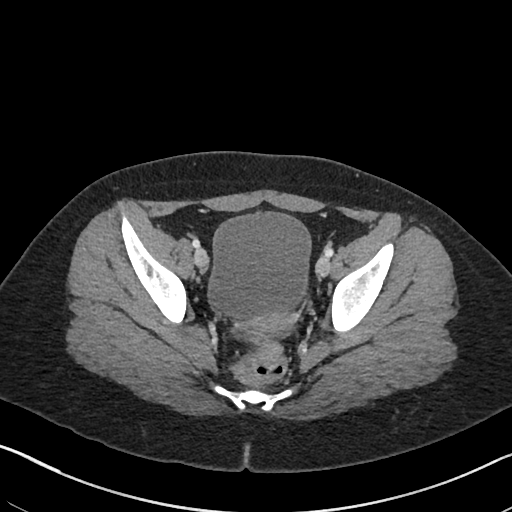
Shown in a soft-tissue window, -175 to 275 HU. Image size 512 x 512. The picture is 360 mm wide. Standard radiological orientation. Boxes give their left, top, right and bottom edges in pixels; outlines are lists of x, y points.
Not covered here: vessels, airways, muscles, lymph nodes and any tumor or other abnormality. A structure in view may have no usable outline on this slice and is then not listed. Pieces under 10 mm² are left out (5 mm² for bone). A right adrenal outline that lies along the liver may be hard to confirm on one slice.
Axial CT image, female aged 9, contrast given.
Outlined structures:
| Label | Position |
|---|---|
| Urinary bladder | outline (261, 211) (288, 214) (307, 229) (311, 250) (306, 292) (295, 309) (250, 319) (233, 318) (213, 307) (207, 299) (214, 269) (214, 234) (226, 220) |
| Rectum | left=231, top=326, right=288, bottom=386 |
| Uterus and cervix | outline (279, 313) (290, 313) (293, 316) (293, 327) (288, 335) (283, 338) (278, 339) (266, 337) (266, 330) (260, 324) (251, 325) (244, 331) (238, 328) (239, 323) (242, 321) (252, 320) (262, 316) |
| Bones | outline (124, 217) (148, 253) (158, 263) (172, 272) (183, 285) (186, 307) (181, 321) (173, 322) (162, 313) (137, 276) (122, 235) (122, 221); outline (217, 386) (230, 392) (236, 398) (239, 394) (251, 390) (260, 392) (271, 397) (274, 397) (286, 390) (290, 390) (291, 392) (285, 397) (276, 400) (272, 406) (267, 410) (263, 408) (263, 406) (266, 403) (263, 400) (252, 403) (245, 399) (242, 399) (241, 402) (244, 406) (240, 408) (228, 396) (219, 393) (215, 389); outline (387, 244) (392, 245) (393, 254) (373, 303) (353, 327) (345, 331) (338, 331) (334, 327) (331, 311) (336, 286) (347, 275) (365, 265) |
| Skin surface | outline (210, 151) (293, 154) (334, 160) (401, 186) (453, 218) (511, 272) (511, 408) (434, 445) (391, 459) (318, 473) (262, 475) (249, 471) (218, 473) (176, 462) (156, 463) (139, 459) (84, 439) (1, 401) (0, 282) (36, 235) (79, 192) (112, 172) (171, 156) |